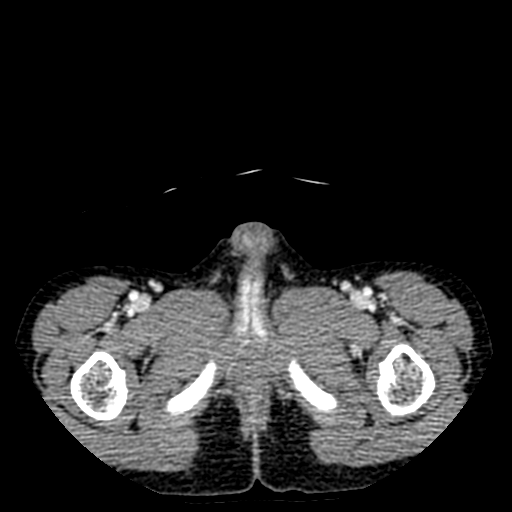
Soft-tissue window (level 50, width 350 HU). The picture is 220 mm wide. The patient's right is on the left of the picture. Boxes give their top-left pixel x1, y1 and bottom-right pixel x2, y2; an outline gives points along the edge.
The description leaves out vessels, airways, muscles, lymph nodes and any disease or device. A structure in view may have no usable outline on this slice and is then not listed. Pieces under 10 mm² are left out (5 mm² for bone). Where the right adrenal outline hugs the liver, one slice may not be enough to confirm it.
CT, axial slice, 5-year-old male, with intravenous and oral contrast.
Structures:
| Organ or tissue | Where |
|---|---|
| Right proximal femur | outline [96, 352, 104, 352, 110, 355, 124, 372, 127, 389, 126, 399, 119, 413, 108, 420, 98, 419, 86, 413, 75, 401, 71, 391, 72, 377] |
| Left proximal femur | outline [399, 344, 410, 347, 427, 364, 433, 375, 434, 386, 431, 393, 418, 407, 406, 413, 394, 414, 383, 406, 378, 395, 378, 383, 381, 377, 379, 363] |
| Other bones | outline [211, 362, 214, 364, 215, 369, 213, 372, 212, 381, 203, 396, 189, 409, 177, 413, 172, 413, 169, 411, 167, 408, 169, 401, 189, 387, 205, 369, 206, 366]; outline [292, 361, 295, 362, 315, 385, 322, 391, 331, 395, 336, 403, 334, 407, 326, 411, 319, 409, 302, 394, 295, 386, 294, 380, 290, 375, 291, 372, 288, 369] |
| Skin surface | outline [248, 223, 273, 228, 306, 258, 321, 266, 397, 260, 442, 268, 463, 281, 481, 307, 489, 331, 490, 350, 469, 396, 424, 448, 369, 484, 321, 494, 251, 490, 225, 496, 194, 497, 155, 490, 118, 471, 86, 447, 46, 402, 24, 363, 18, 345, 22, 316, 37, 291, 55, 276, 76, 268, 108, 264, 179, 270, 199, 260, 233, 230] |